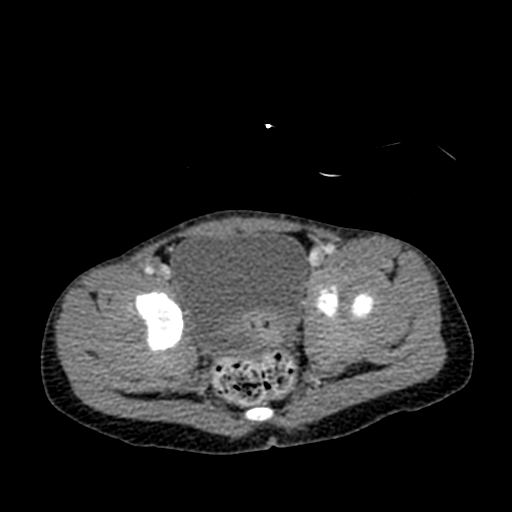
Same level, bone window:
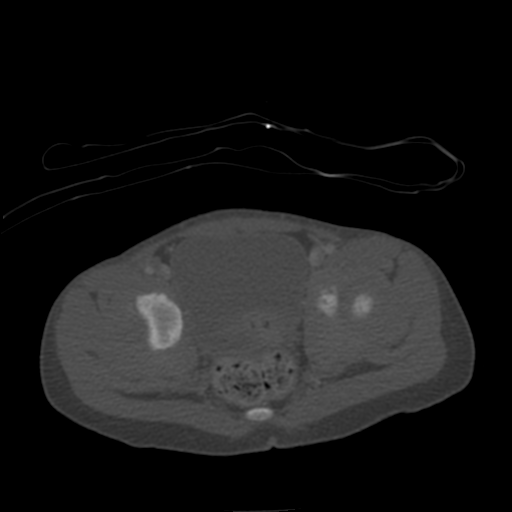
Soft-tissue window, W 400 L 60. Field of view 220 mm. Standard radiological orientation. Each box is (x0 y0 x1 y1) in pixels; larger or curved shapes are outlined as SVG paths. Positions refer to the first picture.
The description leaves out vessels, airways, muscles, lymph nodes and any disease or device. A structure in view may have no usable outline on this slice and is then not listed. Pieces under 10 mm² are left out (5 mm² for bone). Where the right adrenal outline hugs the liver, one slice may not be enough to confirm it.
Pediatric CT, axial slice, 2-year-old boy, with intravenous and oral contrast.
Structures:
Large intestine at (243 311 298 347). The urinary bladder is at outline M270 232L293 237L305 253L307 279L299 307L292 313L250 309L239 318L244 335L241 345L221 350L208 348L172 282L169 269L172 253L181 242L193 237L233 239Z. Rectum: outline M278 346L287 348L293 354L297 365L295 385L286 395L252 406H239L225 401L215 392L210 371L212 363L218 356Z. Left femoral head: (351 293 373 319). Other bones: (136 292 182 350); (246 407 271 419); (317 285 337 316). Skin surface: outline M227 209L280 212L380 232L420 250L446 279L467 322L473 344V363L465 383L436 403L390 416L348 435L316 443L236 454H205L133 445L92 430L62 413L51 402L43 385L41 347L49 314L63 290L89 268L171 226Z.